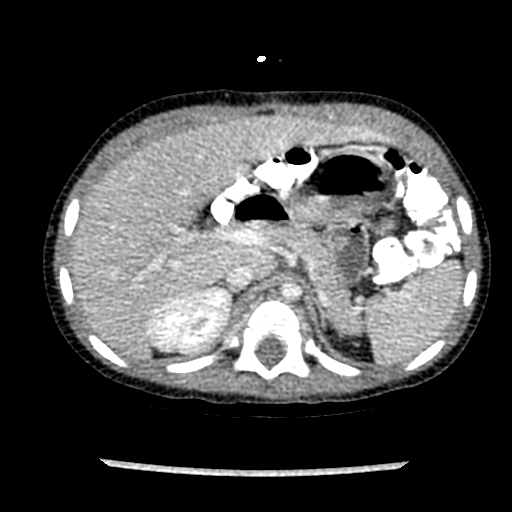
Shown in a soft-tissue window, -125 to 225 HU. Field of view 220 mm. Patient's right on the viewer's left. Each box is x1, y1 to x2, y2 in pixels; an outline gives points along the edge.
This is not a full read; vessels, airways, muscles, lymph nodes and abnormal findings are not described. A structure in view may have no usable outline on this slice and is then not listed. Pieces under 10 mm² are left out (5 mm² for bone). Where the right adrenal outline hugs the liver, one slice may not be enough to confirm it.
CT, axial slice, 2-year-old male, with intravenous and oral contrast.
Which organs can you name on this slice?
Liver, right kidney, large bowel, stomach, vertebral canal, pancreas, small bowel, left adrenal and spleen.
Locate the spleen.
Outline [448, 260, 459, 262, 460, 284, 443, 328, 408, 357, 395, 363, 378, 364, 366, 318, 370, 299].
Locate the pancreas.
Outline [266, 223, 293, 224, 309, 232, 322, 244, 337, 265, 363, 322, 363, 330, 358, 335, 349, 334, 322, 304, 308, 268, 297, 252, 284, 243, 263, 239, 259, 235, 259, 227].
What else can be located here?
- Liver: outline [253, 117, 285, 117, 355, 126, 384, 134, 394, 142, 366, 138, 322, 143, 300, 141, 260, 155, 210, 189, 187, 211, 183, 228, 194, 236, 265, 251, 272, 255, 274, 266, 264, 275, 257, 276, 253, 268, 242, 264, 215, 281, 160, 300, 150, 309, 144, 325, 150, 359, 138, 361, 129, 357, 95, 331, 74, 281, 74, 241, 95, 187, 119, 161, 158, 138, 207, 124]
- Right kidney: outline [208, 287, 225, 290, 231, 299, 225, 325, 216, 343, 210, 349, 196, 353, 155, 348, 148, 336, 148, 323, 152, 313, 173, 298]
- Large bowel: outline [299, 144, 311, 145, 316, 151, 318, 160, 315, 167, 299, 184, 284, 190, 257, 190, 246, 193, 233, 204, 231, 220, 227, 225, 209, 230, 200, 228, 198, 215, 203, 207, 249, 166, 265, 156]; outline [416, 159, 449, 196, 457, 218, 462, 250, 460, 254, 449, 255, 396, 283, 378, 286, 371, 281, 373, 245, 380, 238, 404, 234, 412, 227, 402, 203, 393, 210, 386, 210, 392, 201, 398, 170]
- Stomach: outline [356, 142, 375, 144, 407, 155, 406, 164, 395, 170, 388, 199, 379, 209, 346, 221, 317, 225, 303, 225, 292, 220, 243, 224, 232, 221, 237, 203, 246, 196, 269, 192, 286, 197, 300, 190, 320, 164, 318, 148]
- Vertebral canal: x1=255 y1=334 x2=286 y2=365
- Small bowel: outline [368, 217, 396, 218, 399, 221, 390, 232, 373, 231, 367, 234, 368, 247, 365, 268, 361, 278, 351, 285, 337, 258, 316, 233, 326, 228, 332, 228]
- Left adrenal: outline [319, 306, 337, 324, 345, 336, 335, 331, 327, 320, 325, 321, 325, 331, 324, 330, 320, 320, 318, 308]
- Bone: x1=59 y1=268 x2=72 y2=303; x1=64 y1=199 x2=78 y2=235; outline [90, 336, 95, 336, 122, 360, 125, 365, 119, 365, 103, 356, 93, 346, 89, 338]; x1=167 y1=356 x2=213 y2=372; x1=231 y1=340 x2=237 y2=345; outline [268, 301, 279, 301, 285, 304, 298, 320, 299, 327, 297, 330, 301, 338, 300, 352, 308, 370, 305, 376, 283, 371, 272, 378, 265, 378, 256, 371, 237, 369, 235, 366, 241, 355, 244, 344, 243, 335, 246, 328, 249, 327, 250, 317, 257, 307] with a hole [270, 331, 279, 335, 288, 346, 285, 357, 268, 371, 259, 362, 253, 350, 257, 341]; outline [309, 340, 311, 340, 313, 344, 323, 354, 340, 363, 355, 368, 358, 372, 354, 375, 342, 375, 328, 369, 322, 364, 316, 355, 305, 350, 306, 343]; outline [440, 340, 443, 342, 443, 344, 436, 354, 417, 367, 407, 369, 409, 364, 422, 352]; x1=457 y1=197 x2=471 y2=233; x1=463 y1=271 x2=476 y2=305
- Body surface (skin): outline [210, 89, 366, 92, 404, 104, 435, 129, 478, 198, 487, 225, 491, 254, 490, 284, 481, 318, 461, 353, 445, 370, 414, 387, 350, 403, 217, 405, 167, 399, 126, 387, 99, 373, 73, 350, 53, 318, 43, 278, 46, 229, 62, 187, 95, 140, 126, 113, 158, 98]